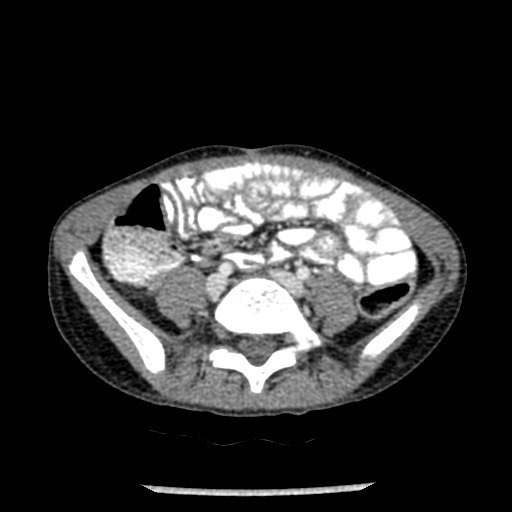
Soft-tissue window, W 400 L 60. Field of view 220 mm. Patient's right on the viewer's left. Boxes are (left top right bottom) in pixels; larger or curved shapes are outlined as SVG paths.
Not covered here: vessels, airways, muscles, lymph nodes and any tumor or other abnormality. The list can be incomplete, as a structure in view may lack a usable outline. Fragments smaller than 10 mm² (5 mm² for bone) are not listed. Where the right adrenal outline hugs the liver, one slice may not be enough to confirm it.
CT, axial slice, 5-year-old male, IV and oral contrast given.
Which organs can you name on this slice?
Small intestine and large intestine.
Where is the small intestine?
Outline M254 162L282 164L343 178L375 194L391 209L411 240L418 259L416 275L380 285L364 284L349 277L336 265L300 256L248 271H242L232 261L219 257L227 253L258 250L278 232L294 227L335 232L343 237L337 225L320 217L267 221L245 235L207 232L186 241L180 239L168 224L161 184L166 180H183L228 166Z.
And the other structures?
- Large intestine: outline M148 182L159 184L169 233L187 260L149 287H141L122 283L110 274L103 261L101 240L115 209L132 192Z; (356 279 414 319)
- Bones: outline M79 251L85 256L90 271L106 295L128 316L157 338L164 354V367L162 370L154 373L146 367L138 349L127 332L107 308L72 274L69 266L73 257Z; outline M244 280L267 281L284 289L320 341L319 344L297 350L294 353L295 362L272 372L264 380L259 392L250 389V383L242 372L214 366L210 354L222 348L241 354L251 365L258 367L274 352L294 348L298 342L289 331L237 332L216 319V309L221 301Z; outline M413 305H416L418 307L417 313L408 326L379 353L374 356L369 354L365 355L363 351L366 346Z
- Skin surface: outline M278 144L311 146L345 158L416 198L449 225L463 249L466 280L457 315L440 343L409 374L373 396L294 415L230 417L172 408L127 395L98 378L66 344L50 308L48 247L60 216L88 194L191 148Z